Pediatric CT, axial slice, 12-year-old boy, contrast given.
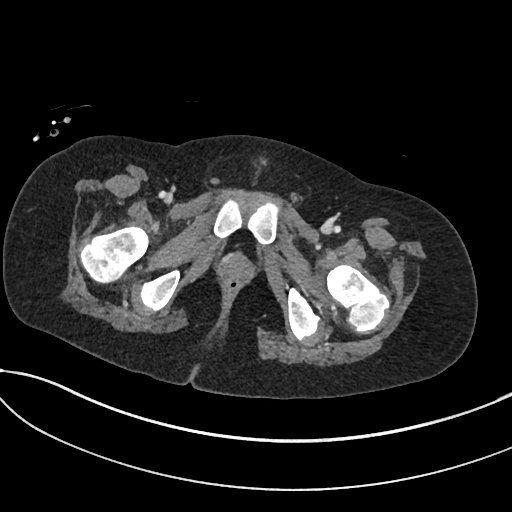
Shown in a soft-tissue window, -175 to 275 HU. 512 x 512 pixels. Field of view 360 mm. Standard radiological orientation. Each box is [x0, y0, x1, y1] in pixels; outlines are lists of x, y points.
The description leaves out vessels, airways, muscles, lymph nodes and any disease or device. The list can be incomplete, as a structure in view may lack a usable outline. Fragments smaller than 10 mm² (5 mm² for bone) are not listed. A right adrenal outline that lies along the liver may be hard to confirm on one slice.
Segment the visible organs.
- Rectum: outline 226,277 235,278 241,282 241,285 236,291 229,292 224,289 223,281
- Prostate: outline 240,257 246,258 252,265 252,272 247,278 242,280 234,276 223,276 220,274 220,267 225,261 238,259
- Right proximal femur: outline 128,226 137,226 146,232 149,238 146,252 127,268 119,280 109,284 93,280 80,259 83,247 97,235
- Left proximal femur: outline 339,264 353,266 389,300 389,305 381,323 369,332 360,333 355,331 346,320 349,311 328,292 326,275 330,269
- Other bones: outline 174,270 177,270 179,272 179,279 167,303 156,310 147,306 143,302 141,297 143,285; outline 230,200 237,204 241,224 239,227 226,236 220,237 215,234 214,225 219,212 223,206; outline 267,203 273,204 277,208 275,237 273,241 269,243 261,243 248,227 248,222 251,216 257,211 257,209; outline 292,288 306,301 313,313 319,318 317,321 317,327 315,331 309,335 304,336 301,339 296,337 289,324 288,294 290,289
- Skin surface: outline 230,134 258,136 296,146 361,180 410,194 439,211 461,238 475,278 475,324 461,355 428,379 380,391 325,399 232,397 167,383 123,369 29,326 15,314 1,285 1,240 20,190 44,160 93,136 118,135 181,144